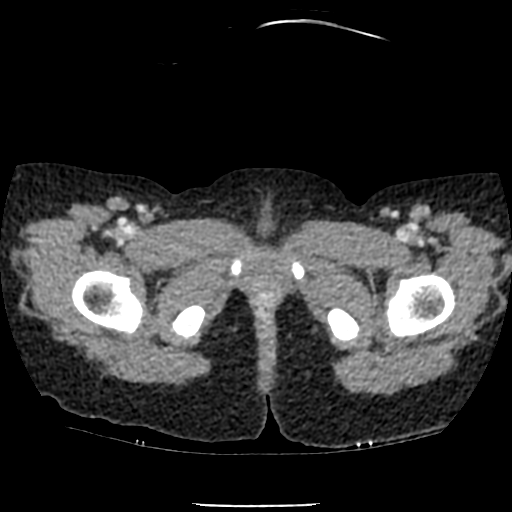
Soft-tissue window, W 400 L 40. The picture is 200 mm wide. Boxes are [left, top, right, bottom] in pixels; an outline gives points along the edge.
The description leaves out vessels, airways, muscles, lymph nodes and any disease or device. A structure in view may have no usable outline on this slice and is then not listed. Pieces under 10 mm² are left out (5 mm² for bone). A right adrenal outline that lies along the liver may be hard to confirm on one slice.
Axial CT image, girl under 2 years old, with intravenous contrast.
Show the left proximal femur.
Outline 432,274 441,276 451,287 454,306 450,314 441,323 425,331 408,336 395,335 389,328 387,310 391,298 398,291 399,281.
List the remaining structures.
Right proximal femur: outline 96,270 107,271 129,279 129,289 141,305 140,321 135,331 121,331 100,325 88,319 76,308 71,296 75,282 85,273
Other bones: [172, 305, 204, 337]; [231, 260, 241, 274]; [292, 262, 303, 278]; [327, 308, 358, 340]
Skin surface: outline 35,163 60,163 134,175 179,189 198,186 245,168 290,168 321,176 353,196 366,196 413,180 463,173 484,174 497,183 510,205 510,209 506,209 511,239 511,272 506,303 510,303 510,307 481,375 457,412 437,431 409,441 325,450 301,445 275,432 265,432 244,441 205,444 83,417 56,403 36,384 1,307 4,302 0,272 4,213 1,204 18,172